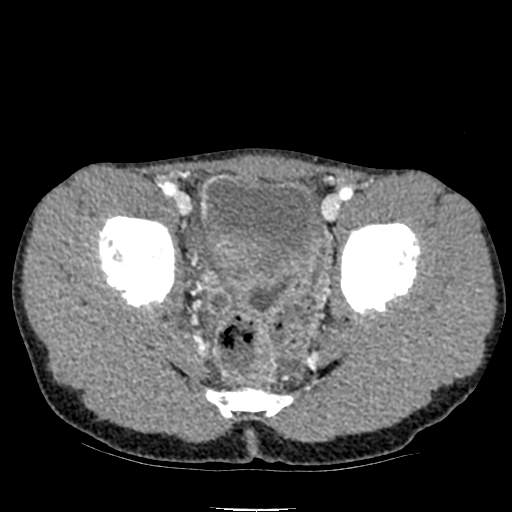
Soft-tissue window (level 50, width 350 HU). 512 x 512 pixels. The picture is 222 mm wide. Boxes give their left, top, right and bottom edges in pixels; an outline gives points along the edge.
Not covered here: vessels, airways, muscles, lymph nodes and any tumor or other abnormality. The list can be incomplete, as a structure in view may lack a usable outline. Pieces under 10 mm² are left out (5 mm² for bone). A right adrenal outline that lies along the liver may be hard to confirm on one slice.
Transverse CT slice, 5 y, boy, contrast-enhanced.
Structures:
| Organ or tissue | Where |
|---|---|
| Small bowel | outline (206, 237) (237, 238) (257, 268) (264, 273) (277, 275) (299, 271) (276, 293) (264, 314) (235, 308) (227, 310) (219, 318) (212, 317) (204, 311) (202, 303) |
| Large bowel | outline (323, 220) (331, 235) (331, 249) (317, 318) (307, 346) (303, 380) (296, 382) (292, 381) (289, 374) (278, 374) (278, 362) (265, 318) (276, 297) (300, 274) (316, 250) (321, 239) |
| Bladder | outline (225, 177) (243, 184) (293, 183) (312, 191) (319, 212) (320, 232) (313, 251) (301, 265) (281, 272) (265, 271) (238, 237) (207, 234) (208, 188) (211, 183) |
| Rectum | outline (231, 311) (256, 314) (265, 323) (275, 363) (274, 376) (269, 383) (236, 385) (226, 382) (219, 374) (214, 359) (214, 342) (222, 320) |
| Bone | outline (117, 216) (145, 220) (168, 233) (173, 247) (173, 282) (161, 300) (135, 306) (127, 301) (119, 289) (109, 284) (100, 258) (100, 234) (106, 223); left=207, top=389, right=291, bottom=416; outline (375, 224) (402, 224) (410, 230) (418, 248) (414, 259) (415, 275) (407, 291) (390, 299) (382, 310) (369, 308) (360, 312) (350, 305) (342, 290) (342, 253) (353, 232) |
| Body surface (skin) | outline (242, 148) (291, 150) (363, 166) (418, 170) (462, 195) (483, 219) (495, 247) (508, 297) (495, 343) (481, 375) (463, 401) (397, 451) (372, 459) (324, 466) (155, 461) (120, 452) (89, 437) (60, 417) (44, 397) (18, 328) (12, 299) (18, 245) (36, 205) (64, 179) (93, 164) (143, 162) |